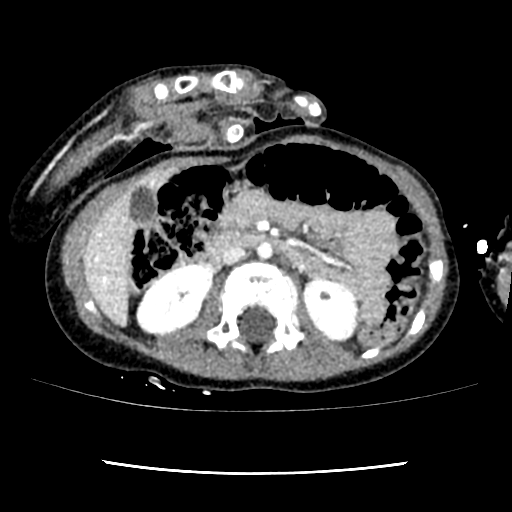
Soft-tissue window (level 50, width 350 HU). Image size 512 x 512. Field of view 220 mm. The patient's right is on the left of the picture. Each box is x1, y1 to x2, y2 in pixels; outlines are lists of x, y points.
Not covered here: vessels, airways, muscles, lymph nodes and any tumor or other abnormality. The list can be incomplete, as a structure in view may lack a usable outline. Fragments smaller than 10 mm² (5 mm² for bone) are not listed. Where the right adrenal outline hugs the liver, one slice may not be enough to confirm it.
Axial CT image, male under 2 years old, IV contrast given.
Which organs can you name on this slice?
Liver, gallbladder, large intestine, right kidney, small intestine, duodenum, spinal canal and left kidney.
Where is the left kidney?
Outline [316, 280, 337, 282, 349, 288, 355, 295, 358, 306, 357, 323, 352, 334, 344, 341, 334, 341, 324, 335, 314, 325, 307, 312, 303, 295, 304, 288, 308, 282].
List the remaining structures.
Liver: outline [125, 192, 128, 193, 126, 210, 132, 225, 132, 236, 125, 280, 127, 320, 124, 325, 119, 326, 104, 313, 94, 298, 84, 271, 83, 255, 94, 226]; x1=146 y1=167 x2=174 y2=185
Gallbladder: x1=127 y1=181 x2=156 y2=226
Large intestine: outline [210, 162, 222, 163, 231, 169, 236, 189, 225, 202, 211, 230, 205, 260, 174, 267, 138, 294, 131, 295, 127, 290, 127, 277, 132, 237, 136, 228, 150, 225, 156, 217, 156, 187, 183, 166]; outline [281, 141, 322, 143, 369, 160, 400, 185, 421, 214, 426, 231, 421, 294, 413, 318, 395, 343, 363, 348, 356, 341, 357, 331, 363, 326, 376, 324, 386, 308, 383, 291, 390, 276, 384, 267, 397, 244, 394, 219, 380, 209, 339, 212, 277, 201, 262, 188, 248, 184, 243, 176, 244, 160, 263, 146]
Right kidney: outline [191, 264, 210, 264, 213, 268, 211, 285, 203, 298, 197, 316, 191, 322, 166, 333, 150, 333, 143, 330, 138, 324, 136, 315, 146, 292, 169, 272]
Small intestine: x1=207 y1=249 x2=223 y2=273; outline [250, 188, 261, 189, 273, 202, 299, 204, 339, 214, 384, 211, 391, 217, 395, 245, 383, 264, 389, 278, 381, 290, 385, 304, 376, 322, 369, 325, 358, 322, 358, 298, 348, 285, 327, 278, 309, 279, 288, 262, 294, 248, 303, 248, 330, 265, 354, 270, 342, 258, 312, 243, 308, 239, 306, 222, 291, 232, 281, 233, 269, 219, 259, 219, 254, 229, 228, 227, 212, 235, 226, 203, 239, 191]
Duodenum: outline [229, 229, 239, 229, 268, 234, 282, 240, 288, 244, 292, 248, 292, 250, 289, 254, 286, 255, 269, 241, 262, 240, 250, 248, 241, 246, 231, 246, 221, 253, 215, 253, 210, 247, 214, 237, 220, 232]
Spinal canal: x1=238 y1=306 x2=275 y2=344
Bones: x1=87 y1=302 x2=93 y2=308; x1=155 y1=85 x2=167 y2=98; x1=175 y1=76 x2=196 y2=92; outline [251, 263, 275, 269, 291, 287, 293, 292, 291, 318, 295, 328, 302, 335, 292, 348, 274, 351, 270, 349, 276, 338, 277, 319, 267, 307, 259, 303, 244, 306, 236, 317, 238, 335, 235, 340, 240, 347, 231, 342, 219, 346, 208, 337, 209, 331, 222, 319, 222, 295, 232, 273]; x1=213 y1=71 x2=238 y2=90; x1=228 y1=125 x2=242 y2=141; x1=300 y1=99 x2=319 y2=114; x1=365 y1=350 x2=376 y2=357; x1=411 y1=313 x2=423 y2=332; x1=430 y1=261 x2=441 y2=279
Skin surface: outline [182, 64, 243, 64, 272, 74, 317, 99, 337, 130, 408, 164, 427, 181, 437, 197, 457, 253, 461, 285, 445, 326, 418, 357, 390, 375, 335, 391, 204, 393, 173, 385, 155, 371, 132, 373, 99, 363, 66, 336, 48, 301, 42, 251, 19, 239, 11, 230, 8, 214, 16, 187, 54, 138, 103, 94, 146, 72]; x1=478 y1=232 x2=510 y2=305